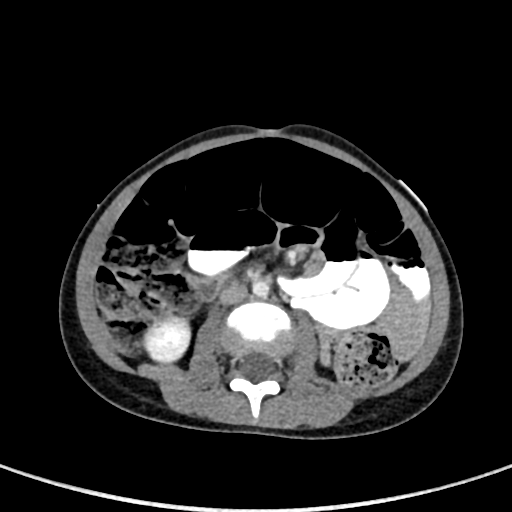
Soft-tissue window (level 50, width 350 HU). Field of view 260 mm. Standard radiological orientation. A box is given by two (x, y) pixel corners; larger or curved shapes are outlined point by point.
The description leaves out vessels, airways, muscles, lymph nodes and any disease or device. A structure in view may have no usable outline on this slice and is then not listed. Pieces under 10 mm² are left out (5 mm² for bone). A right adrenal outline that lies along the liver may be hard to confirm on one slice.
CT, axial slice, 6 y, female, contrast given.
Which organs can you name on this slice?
Small intestine, large intestine and right kidney.
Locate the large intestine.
Outline (265, 135) (290, 138) (359, 166) (362, 175) (357, 189) (355, 216) (343, 217) (320, 227) (286, 223) (258, 207) (218, 211) (214, 224) (202, 227) (188, 240) (183, 261) (183, 268) (202, 299) (197, 311) (190, 317) (171, 316) (152, 323) (143, 333) (139, 355) (127, 356) (118, 352) (105, 333) (94, 301) (93, 286) (104, 240) (134, 191) (152, 172) (175, 159) (188, 159) (215, 146); outline (370, 325) (382, 328) (389, 334) (399, 361) (398, 370) (388, 382) (378, 387) (351, 388) (341, 383) (335, 375) (334, 349) (339, 338) (345, 332).
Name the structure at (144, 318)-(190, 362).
Right kidney.
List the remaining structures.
Small intestine: outline (366, 171) (376, 175) (389, 189) (416, 233) (425, 258) (431, 294) (430, 315) (423, 341) (411, 358) (403, 360) (398, 355) (394, 340) (384, 326) (367, 322) (349, 327) (335, 336) (329, 364) (324, 366) (319, 360) (320, 345) (313, 318) (304, 309) (290, 305) (290, 297) (276, 283) (272, 267) (266, 261) (254, 263) (229, 278) (211, 301) (204, 299) (189, 274) (188, 264) (189, 244) (200, 230) (216, 225) (223, 214) (246, 209) (259, 210) (283, 224) (317, 229) (353, 219) (359, 213) (360, 184)
Skeleton: (228, 302)-(289, 340); outline (236, 378) (246, 380) (252, 384) (258, 384) (265, 381) (274, 381) (278, 385) (279, 389) (277, 392) (267, 393) (261, 398) (259, 403) (259, 411) (255, 415) (252, 412) (252, 408) (248, 397) (243, 392) (236, 391) (231, 387) (231, 382)
Outer skin contour: outline (230, 125) (266, 132) (308, 125) (332, 132) (359, 148) (385, 172) (408, 187) (426, 208) (455, 267) (461, 291) (463, 331) (449, 380) (434, 401) (416, 416) (383, 431) (336, 439) (295, 439) (197, 430) (124, 411) (93, 391) (75, 370) (62, 340) (58, 307) (66, 262) (85, 223) (100, 202) (133, 172) (195, 134)